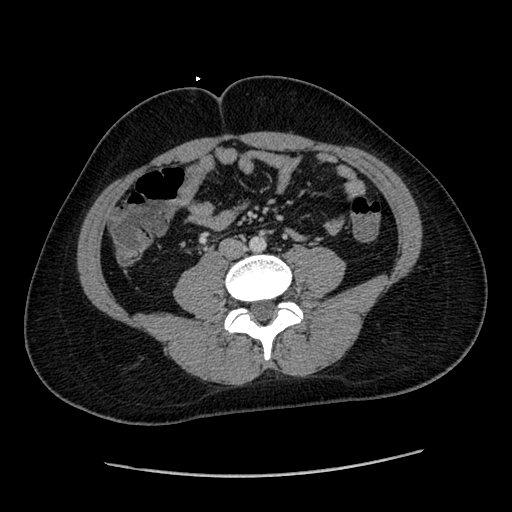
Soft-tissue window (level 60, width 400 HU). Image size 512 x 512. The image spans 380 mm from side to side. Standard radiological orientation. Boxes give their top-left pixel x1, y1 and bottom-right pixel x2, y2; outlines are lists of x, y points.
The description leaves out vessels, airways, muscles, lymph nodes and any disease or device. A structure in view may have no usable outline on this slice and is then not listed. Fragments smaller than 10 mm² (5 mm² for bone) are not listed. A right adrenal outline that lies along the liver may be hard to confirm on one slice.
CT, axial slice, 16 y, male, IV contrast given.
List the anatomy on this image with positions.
Small intestine: outline [223, 147, 230, 147, 238, 153, 261, 151, 286, 156, 296, 154, 300, 156, 300, 159, 281, 195, 278, 193, 280, 171, 273, 165, 254, 159, 253, 170, 245, 172, 237, 159, 233, 163, 216, 162, 201, 181, 196, 198, 206, 201, 216, 213, 241, 204, 234, 218, 222, 230, 216, 230, 193, 223, 181, 203, 180, 195, 189, 167, 213, 150]; outline [286, 226, 305, 236, 305, 238, 301, 241, 296, 241, 292, 239, 284, 231, 284, 228]; x1=318 y1=153 x2=336 y2=162; x1=325 y1=216 x2=343 y2=234; outline [338, 164, 346, 164, 355, 170, 356, 176, 364, 183, 365, 192, 363, 194, 358, 193, 351, 198, 349, 198, 346, 195, 345, 188, 348, 180, 336, 172, 335, 167]. Large intestine: outline [165, 165, 179, 165, 185, 170, 185, 180, 179, 192, 175, 212, 165, 232, 150, 242, 140, 258, 131, 265, 122, 266, 118, 262, 114, 240, 107, 226, 108, 215, 136, 177]; x1=350 y1=196 x2=380 y2=243. The skeleton is at outline [288, 302, 294, 303, 301, 310, 303, 316, 298, 323, 285, 327, 275, 335, 272, 340, 268, 359, 265, 359, 264, 357, 264, 347, 260, 340, 245, 332, 230, 332, 224, 327, 224, 322, 229, 313, 240, 308, 246, 310, 245, 312, 250, 319, 259, 327, 270, 325, 277, 317, 277, 313, 281, 309, 278, 306, 279, 304]; x1=226 y1=255 x2=291 y2=301. The outer skin contour is at outline [253, 76, 294, 78, 339, 96, 411, 153, 439, 181, 465, 219, 485, 267, 487, 301, 475, 341, 454, 367, 434, 381, 405, 393, 377, 399, 228, 413, 165, 425, 118, 423, 65, 403, 47, 388, 30, 362, 24, 341, 24, 312, 32, 275, 48, 232, 87, 160, 110, 127, 142, 101, 168, 90, 192, 86, 220, 92, 239, 80].